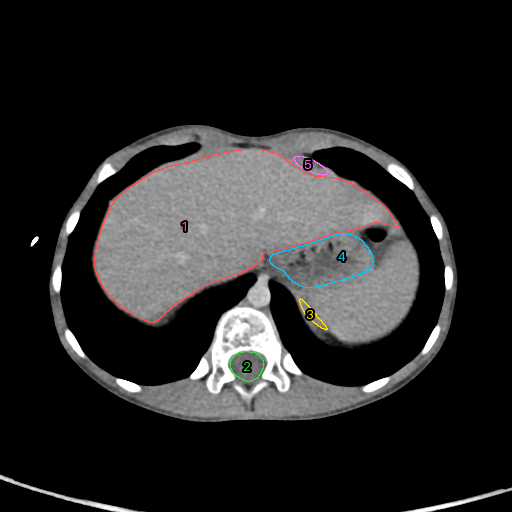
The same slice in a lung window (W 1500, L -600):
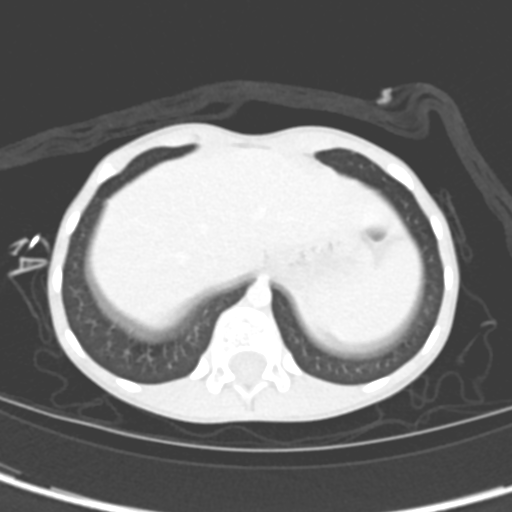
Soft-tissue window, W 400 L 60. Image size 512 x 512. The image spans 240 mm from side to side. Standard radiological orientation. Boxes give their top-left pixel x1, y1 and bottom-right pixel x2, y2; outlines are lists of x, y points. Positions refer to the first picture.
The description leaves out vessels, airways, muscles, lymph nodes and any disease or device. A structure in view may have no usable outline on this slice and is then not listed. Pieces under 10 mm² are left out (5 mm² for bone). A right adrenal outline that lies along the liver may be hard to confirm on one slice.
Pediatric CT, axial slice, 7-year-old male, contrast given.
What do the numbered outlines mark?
1: liver
2: spinal canal
3: left adrenal gland
4: stomach
5: heart
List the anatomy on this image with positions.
- Spinal canal: x1=230 y1=351 x2=264 y2=381
- Right lung: outline [186, 144, 195, 148, 181, 157, 154, 165, 126, 183, 105, 202, 89, 246, 89, 277, 114, 312, 150, 332, 160, 332, 173, 326, 205, 296, 252, 280, 244, 295, 219, 314, 207, 348, 188, 375, 163, 383, 137, 383, 101, 367, 82, 348, 64, 312, 62, 267, 70, 235, 96, 189, 104, 181, 145, 150]; 29.0 cm²
- Left lung: outline [331, 148, 346, 148, 366, 156, 412, 193, 429, 220, 443, 266, 443, 298, 435, 324, 423, 346, 392, 373, 358, 385, 325, 381, 309, 375, 298, 366, 284, 344, 272, 314, 271, 284, 280, 286, 289, 295, 303, 327, 318, 344, 333, 352, 365, 354, 390, 343, 412, 317, 422, 287, 422, 262, 402, 220, 381, 195, 317, 159, 316, 153]; 24.0 cm²
- Heart: x1=294 y1=156 x2=328 y2=174
- Liver: outline [241, 149, 274, 152, 312, 175, 350, 182, 381, 203, 398, 226, 374, 222, 284, 249, 266, 251, 254, 266, 196, 290, 154, 322, 126, 311, 104, 289, 94, 268, 100, 230, 114, 200, 156, 170]; 62.9 cm²
- Spleen: outline [400, 241, 411, 247, 416, 260, 415, 286, 407, 309, 391, 328, 376, 337, 357, 342, 340, 339, 313, 307, 310, 292, 374, 269, 391, 246]; 13.8 cm²
- Stomach: outline [341, 233, 358, 237, 368, 247, 373, 257, 372, 265, 368, 270, 324, 285, 303, 287, 289, 279, 282, 270, 269, 261, 270, 256, 277, 252]; 8.4 cm²
- Large intestine: x1=361 y1=225 x2=390 y2=248; 1.1 cm²
- Left adrenal gland: outline [300, 298, 310, 307, 326, 326, 327, 329, 321, 328, 306, 316, 300, 305]
- Bones: x1=54 y1=267 x2=61 y2=290; x1=65 y1=330 x2=83 y2=356; x1=67 y1=212 x2=78 y2=232; x1=98 y1=164 x2=114 y2=181; x1=116 y1=379 x2=140 y2=391; x1=191 y1=358 x2=208 y2=379; outline [237, 307, 254, 309, 269, 320, 280, 345, 279, 365, 289, 380, 286, 390, 281, 391, 274, 381, 262, 377, 267, 360, 262, 353, 252, 349, 232, 354, 227, 366, 234, 378, 224, 382, 216, 393, 209, 390, 207, 382, 213, 372, 211, 350, 218, 326, 222, 318]; x1=283 y1=354 x2=300 y2=374; x1=363 y1=378 x2=388 y2=392; x1=388 y1=164 x2=413 y2=188; x1=423 y1=326 x2=439 y2=353; x1=431 y1=216 x2=442 y2=238; x1=445 y1=267 x2=451 y2=288
- Skin surface: outline [181, 126, 210, 126, 246, 135, 296, 128, 326, 129, 384, 154, 408, 173, 443, 226, 452, 266, 450, 307, 444, 335, 431, 357, 412, 377, 382, 397, 326, 417, 193, 421, 164, 415, 125, 399, 99, 381, 72, 355, 60, 333, 54, 289, 58, 255, 68, 219, 109, 158, 160, 132]